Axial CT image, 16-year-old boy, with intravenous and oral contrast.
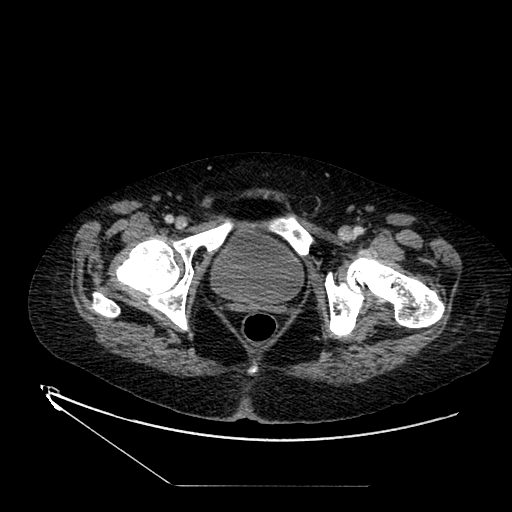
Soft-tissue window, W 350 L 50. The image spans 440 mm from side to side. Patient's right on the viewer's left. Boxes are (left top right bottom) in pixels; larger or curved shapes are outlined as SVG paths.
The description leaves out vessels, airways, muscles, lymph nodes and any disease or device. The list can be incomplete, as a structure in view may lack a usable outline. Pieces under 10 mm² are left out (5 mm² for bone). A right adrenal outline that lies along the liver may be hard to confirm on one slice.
Structures:
- Urinary bladder: outline M240 228H252L272 236L298 258L304 277L302 287L296 295L281 303H249L213 292L209 281L212 264L230 236Z; 40.7 cm²
- Rectum: (241 311 277 347); 7.5 cm²
- Right femoral head: (92 292 120 317); (117 239 179 294); 22.0 cm²
- Left proximal femur: outline M360 258H369L426 284L440 298L444 307L442 316L436 322L422 327H409L399 323L395 317V309L389 301L369 289L357 291L351 287L347 272L350 265Z; 26.5 cm²
- Other bones: outline M226 221L229 222L231 227L221 244L210 252L204 245H200L191 257L193 275L186 294L184 308L187 329L183 330L163 312L152 307L147 299L151 295L168 290L173 285L175 287L184 277L186 271L184 260L173 246V242L217 227Z; outline M290 217L295 219L309 234L312 240L309 244L308 252L305 255L299 254L282 235L273 231L269 227L271 223L275 220L281 218L287 219Z; (325 273 364 337)
- Skin surface: outline M236 152H280L327 162L437 206L483 234L511 265L510 290L503 319L486 363L434 391L354 419L317 425H265L247 419L207 421L177 413L115 387L48 351L30 324L28 290L40 258L56 235L85 208L119 188L194 160Z